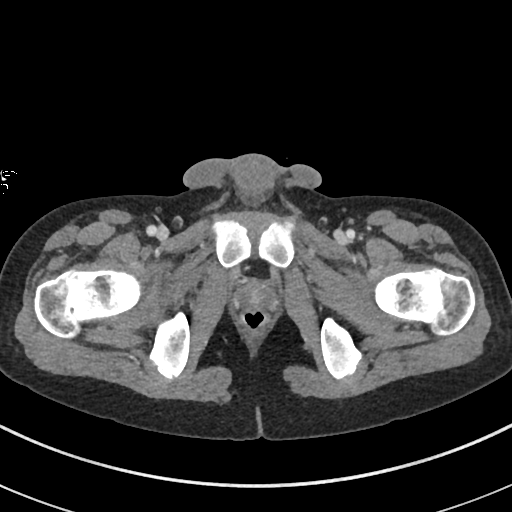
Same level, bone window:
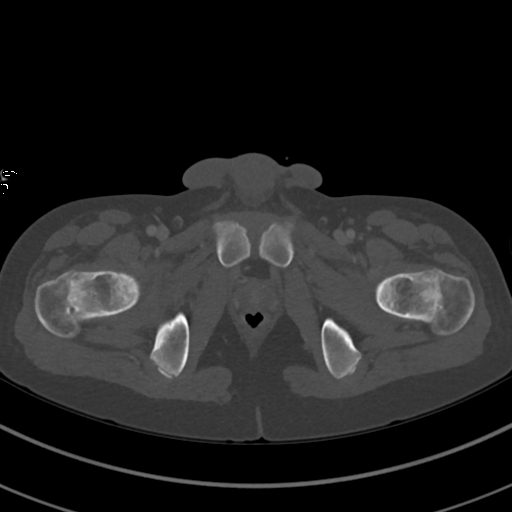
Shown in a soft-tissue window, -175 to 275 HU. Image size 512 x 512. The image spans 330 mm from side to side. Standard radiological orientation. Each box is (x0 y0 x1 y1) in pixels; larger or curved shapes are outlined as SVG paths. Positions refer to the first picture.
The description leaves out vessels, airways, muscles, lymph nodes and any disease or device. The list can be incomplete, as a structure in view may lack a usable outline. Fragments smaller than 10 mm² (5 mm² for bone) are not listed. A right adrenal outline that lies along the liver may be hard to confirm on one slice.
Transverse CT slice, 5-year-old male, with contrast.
On this slice:
Rectum: (240 309 268 332)
Prostate gland: (238 281 271 307)
Gonads: (184 159 225 185); (291 165 321 187)
Upper right femur: outline M104 270L126 273L137 280L139 297L132 307L114 314L82 319L79 322V331L72 337H60L42 324L34 308L39 285L68 271Z
Upper left femur: outline M429 269H438L453 276L466 278L471 285L473 310L467 321L453 333L438 334L428 322L394 315L383 310L376 302L375 289L382 279L393 274Z
Remaining bones: (150 312 189 378); (214 221 250 267); (259 222 293 267); (321 318 361 378)
Body surface (skin): outline M244 154H260L283 164L317 169L322 175V189L331 196L417 198L443 206L464 219L487 243L510 287V372L451 403L378 429L291 443L265 439L196 441L146 433L62 405L1 375V262L37 220L60 206L88 198L174 194L195 164Z